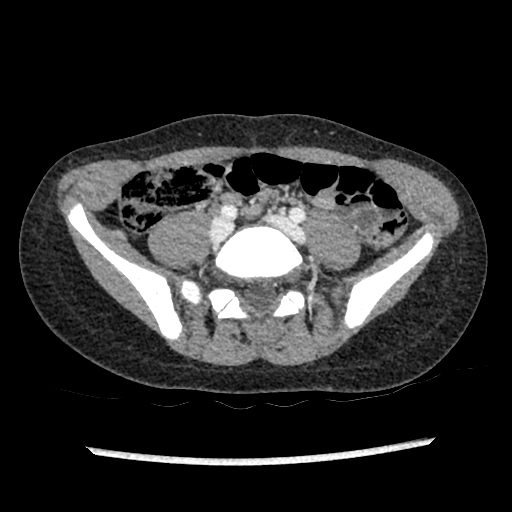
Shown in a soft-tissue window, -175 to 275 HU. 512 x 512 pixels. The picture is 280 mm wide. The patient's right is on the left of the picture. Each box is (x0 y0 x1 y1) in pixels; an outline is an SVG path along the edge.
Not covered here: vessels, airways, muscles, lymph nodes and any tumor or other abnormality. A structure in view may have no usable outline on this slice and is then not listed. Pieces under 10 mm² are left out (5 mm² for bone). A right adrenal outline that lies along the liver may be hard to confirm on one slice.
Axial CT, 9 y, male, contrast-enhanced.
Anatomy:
[{"structure": "large intestine", "location": ["outline M203 162H219L227 168L219 190L211 199L200 205L172 212L144 233H133L122 226L118 213V197L121 185L129 177L147 168Z", "outline M400 208H402L407 214L410 222V228L393 245L385 249H374L363 244L360 241L359 239L365 236L379 221Z"]},
{"structure": "small intestine", "location": ["outline M253 151H268L318 163L368 166L396 189L402 204L381 217L367 233L358 234L338 212L311 204L298 183H288L273 191L262 216L248 219L235 204L222 202L220 195L230 188L225 182L230 162Z"]},
{"structure": "skeleton", "location": ["outline M77 204L82 206L94 233L111 250L129 262L165 278L173 309L181 324V331L176 338L166 337L160 331L154 315L132 283L70 223L68 215Z", "(182 281 199 303)", "(209 289 246 318)", "outline M259 226H267L281 232L295 247L301 256V262L281 275L247 278L232 275L216 264L218 253L237 232L245 228Z", "(274 291 304 316)", "outline M426 233L430 234L433 240L428 254L390 286L359 325L349 327L345 322V315L354 285L363 278L386 268L405 255Z"]},
{"structure": "outer skin contour", "location": ["outline M209 114H302L324 118L427 156L460 181L477 210L483 228L487 256L485 281L467 327L434 367L406 385L365 393L224 394L167 389L131 381L96 365L67 346L49 329L28 295L19 257L24 214L44 175L59 159L79 148Z"]}]